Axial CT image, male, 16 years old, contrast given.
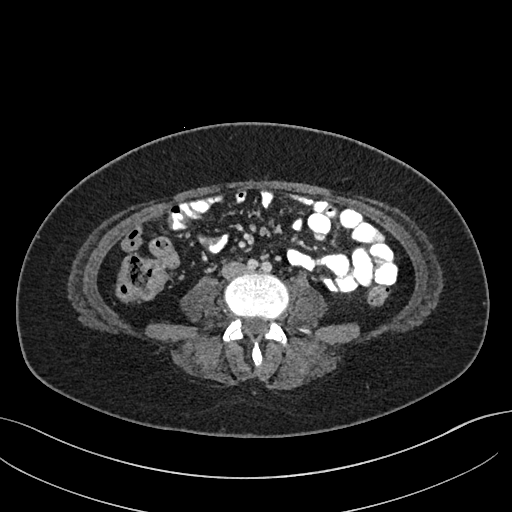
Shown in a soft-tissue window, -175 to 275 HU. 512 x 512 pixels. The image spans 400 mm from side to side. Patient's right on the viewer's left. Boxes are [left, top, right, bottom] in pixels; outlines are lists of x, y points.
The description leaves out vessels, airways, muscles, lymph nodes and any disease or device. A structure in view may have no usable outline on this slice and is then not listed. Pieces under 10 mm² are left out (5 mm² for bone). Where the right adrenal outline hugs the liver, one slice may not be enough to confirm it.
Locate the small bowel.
Outline 136,225 139,225 142,228 142,232 140,235 143,242 137,250 130,252 123,251 120,247 120,242; outline 159,236 166,237 172,243 177,253 179,258 179,265 175,269 168,268 148,248 148,242; outline 217,194 222,194 224,196 224,201 222,203 218,201 213,203 200,219 193,219 188,228 182,231 170,230 167,218 168,209 172,204; outline 198,232 202,232 210,237 218,237 227,233 229,234 229,237 226,244 219,252 215,254 210,254 203,248 196,238 195,235; [235, 190, 246, 203]; [260, 192, 273, 208]; outline 289,193 315,201 326,201 339,210 349,208 359,213 365,222 385,237 384,241 392,250 392,261 397,267 395,282 389,285 373,281 368,286 358,285 350,291 337,292 330,290 319,277 321,274 331,279 336,277 327,266 316,265 308,270 301,265 292,265 287,257 290,248 316,259 332,254 345,254 351,265 353,251 365,244 355,241 351,237 353,229 345,228 336,216 330,218 328,233 322,240 317,240 307,224 314,207 310,203 290,197; [292, 218, 302, 230].
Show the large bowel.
Outline 133,252 144,258 157,260 165,267 169,274 163,289 150,300 141,303 122,302 115,294 116,277 120,263 125,256; outline 380,285 389,286 392,289 391,292 380,306 375,306 368,303 367,296 369,292 376,286.
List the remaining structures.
Bone: outline 237,319 241,323 240,330 242,336 238,339 231,339 226,341 223,337 224,333 229,325; outline 254,274 262,277 265,275 271,276 277,279 286,290 287,303 281,312 273,318 259,315 238,315 229,307 226,301 226,290 232,281 244,275 250,276; [252, 342, 261, 365]; outline 272,323 277,324 281,328 286,337 285,343 267,338 265,336 270,330 270,326
Body surface (skin): outline 229,122 291,124 352,138 404,162 430,180 451,201 473,237 489,294 489,314 481,346 469,366 454,381 400,411 368,423 317,435 241,439 153,429 121,421 63,397 30,370 22,354 16,327 16,292 26,253 50,211 89,174 143,144 184,130